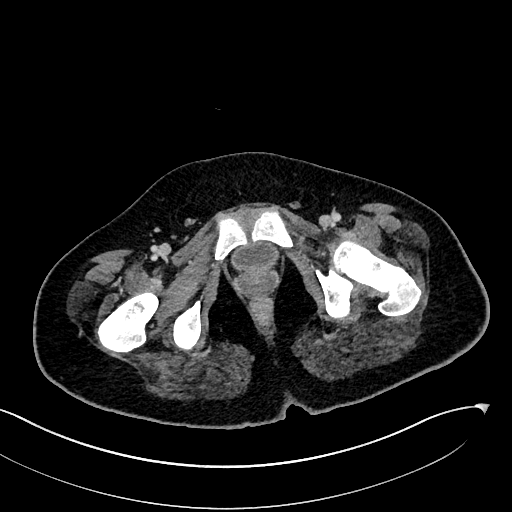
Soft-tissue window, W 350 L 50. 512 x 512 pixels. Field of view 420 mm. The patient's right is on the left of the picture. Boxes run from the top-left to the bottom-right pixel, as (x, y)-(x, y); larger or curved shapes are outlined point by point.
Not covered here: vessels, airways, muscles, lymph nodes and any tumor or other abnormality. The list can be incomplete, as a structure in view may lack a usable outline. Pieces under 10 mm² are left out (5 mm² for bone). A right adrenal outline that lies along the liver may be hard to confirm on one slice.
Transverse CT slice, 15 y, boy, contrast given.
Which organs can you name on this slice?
Right proximal femur, urinary bladder, prostate, rectum and left proximal femur.
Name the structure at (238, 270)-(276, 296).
Prostate.
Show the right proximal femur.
At (98, 292)-(158, 352).
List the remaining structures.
Urinary bladder: (230, 240)-(279, 270)
Rectum: (249, 295)-(273, 322)
Left proximal femur: outline (342, 242) (352, 242) (367, 249) (377, 258) (403, 269) (421, 293) (413, 308) (399, 315) (382, 313) (378, 309) (378, 304) (387, 299) (389, 294) (350, 277) (334, 262) (334, 252)
Other bones: (173, 301)-(200, 349); (215, 219)-(246, 259); (252, 212)-(292, 247); (316, 270)-(352, 317)
Skin surface: outline (240, 152) (278, 154) (366, 178) (399, 190) (434, 210) (457, 237) (487, 294) (489, 318) (478, 341) (446, 365) (364, 401) (322, 413) (292, 407) (277, 421) (238, 429) (167, 425) (120, 415) (89, 405) (51, 382) (36, 360) (32, 328) (38, 293) (53, 266) (165, 174) (191, 162)